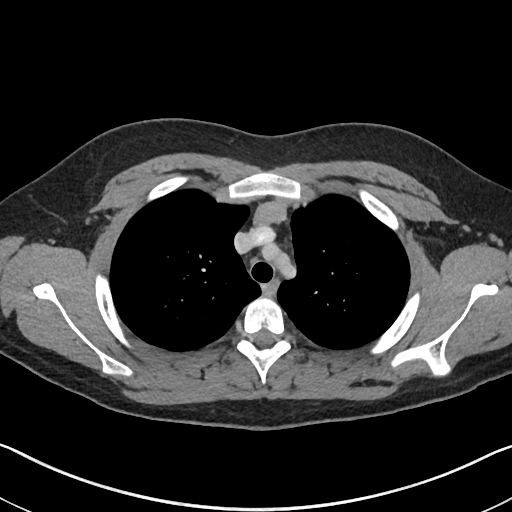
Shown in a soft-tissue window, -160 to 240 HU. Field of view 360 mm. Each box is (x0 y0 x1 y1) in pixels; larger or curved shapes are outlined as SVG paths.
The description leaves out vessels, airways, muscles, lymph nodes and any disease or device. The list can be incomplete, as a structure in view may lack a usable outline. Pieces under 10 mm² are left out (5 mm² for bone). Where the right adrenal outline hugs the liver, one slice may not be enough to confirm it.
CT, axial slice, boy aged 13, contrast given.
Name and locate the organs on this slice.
- Right lung: outline M180 190H199L218 204L247 209L245 220L233 236V248L260 293L241 308L222 335L193 349L177 350L149 343L123 321L112 296L110 270L118 239L133 217L151 202Z
- Thymus: outline M270 201L282 203L286 206V218L279 223H272L269 225H257L254 227L252 222L256 209L259 205Z
- Vertebral canal: outline M261 329H266L271 333L273 337L272 343L266 348L259 347L254 339V334Z
- Esophagus: outline M274 278L278 279L279 281L276 290L271 294H264L260 284L266 285Z
- Left lung: outline M331 194L356 202L387 227L399 241L409 265L407 292L391 324L376 337L352 347H327L313 341L296 326L278 300L281 284L298 275L292 217L297 210Z
- Bone: outline M43 283H47L53 288L55 296L66 315L85 338L102 353L126 366L131 371L128 375L124 373H107L103 370V364L100 356L70 326L60 308L50 299L39 298L33 292V289L36 286Z; outline M98 276L107 282L117 323L126 343L121 341L111 331L104 321L99 310L95 289L96 278Z; outline M172 178H184L185 180L183 183L174 189L162 195L153 198L149 197L150 192L156 186Z; outline M262 173L273 174L280 177L278 178L279 179H285L298 183L299 197H289L277 195L274 193L254 194L242 197L230 196L229 188L231 185L256 174Z; outline M243 340L249 342L258 351L271 349L280 341L287 342L290 347L269 366L265 373V381L263 382L257 368L252 361L237 347V345Z; outline M259 299H268L279 308L283 323V330L280 333H274L266 327H261L252 333H249L245 330L244 321L246 317V311L253 302Z; outline M363 191L374 197L391 211L397 221V226L395 228L383 222L367 208L361 196V192Z; outline M416 294L418 295L417 308L413 319L404 334L387 349L380 352H374L373 350L382 336L395 322L409 300Z; outline M477 284L495 285L498 289L494 294H484L476 298L462 320L449 335L444 347V358L449 367L447 372L443 374L434 373L427 361L421 357L407 359L396 365L392 364L393 360L399 353L431 342L448 330L462 316L468 306L471 291Z
- Body surface (skin): outline M156 118L201 120L266 135L344 122L383 124L428 140L479 174L510 188V375L449 399L385 415L256 431L160 421L114 411L1 355V198L34 180L94 137L124 124Z